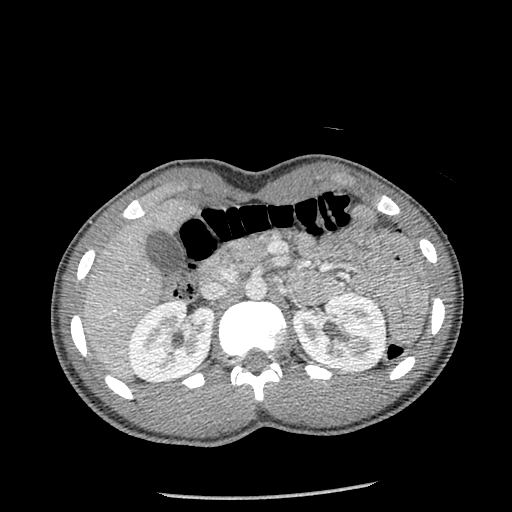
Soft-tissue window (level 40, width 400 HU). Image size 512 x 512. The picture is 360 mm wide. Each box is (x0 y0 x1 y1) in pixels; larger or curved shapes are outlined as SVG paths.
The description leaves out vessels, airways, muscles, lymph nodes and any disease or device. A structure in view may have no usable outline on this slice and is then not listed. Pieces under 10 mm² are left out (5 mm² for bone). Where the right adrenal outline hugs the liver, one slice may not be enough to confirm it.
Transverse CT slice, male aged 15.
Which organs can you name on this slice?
Liver, right kidney, gallbladder, large intestine, duodenum, pancreas, spinal canal, small intestine and left kidney.
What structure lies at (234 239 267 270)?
Pancreas.
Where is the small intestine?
Outline M356 204L371 209L381 228L404 235L422 262L427 314L420 333L413 341L392 337L384 310L364 293L344 291L320 304L308 305L293 299L283 284L284 272L301 258L288 234L299 231L315 240L339 235L352 225Z.
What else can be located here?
- Liver: outline M171 198L198 205L173 231L155 227L142 237L143 257L161 276V297L139 318L129 334L126 355L134 378L125 381L103 366L86 337L84 308L88 282L105 245L128 224Z
- Right kidney: outline M174 300L185 303L187 314L200 307L213 312L207 354L194 369L177 379L165 382L140 379L132 371L129 362V344L134 329L152 309Z
- Gallbladder: (144 229 184 275)
- Large intestine: outline M328 190H341L352 197V221L346 229L330 235H317L298 228H286L224 243L197 265L198 296L194 301L163 298L164 280L181 275L187 267L178 228L199 209L252 203L287 204Z; (384 338 410 365)
- Duodenum: (200 248 231 269)
- Spinal canal: (244 352 267 371)
- Left kidney: outline M349 292L372 301L381 311L385 322L383 353L372 367L361 371L341 370L314 361L300 344L292 324V317L297 311L306 310L321 317L325 313L324 306L327 302Z
- Bones: (70 316 86 354); (78 251 93 278); outline M108 376H111L124 383L129 389L131 397L125 398L114 392L106 383V378Z; (124 201 143 218); (183 374 203 387); outline M241 302H270L281 312L285 325L272 336L274 341L270 349L264 350L252 347L243 356H239L228 354L221 346L219 337L220 320L229 308Z; outline M272 364L278 365L281 370V374L277 381H269L263 386V397L261 399L256 398L253 388L249 384H234L230 378L233 369L237 366L243 371L249 372L257 376L265 370H267Z; (306 365 330 379); (378 196 398 214); outline M409 357H412L414 360V363L410 369L402 376L392 379L390 377V374L394 368Z; (420 240 435 261); (432 299 444 333)
- Skin surface: outline M308 154L344 158L376 172L416 200L446 235L461 273L463 313L453 351L434 381L397 413L361 429L337 435H308L266 426L224 445L196 447L141 439L101 418L84 402L66 377L54 348L50 324L56 271L66 248L82 225L138 177L167 162L208 158L246 170H261Z